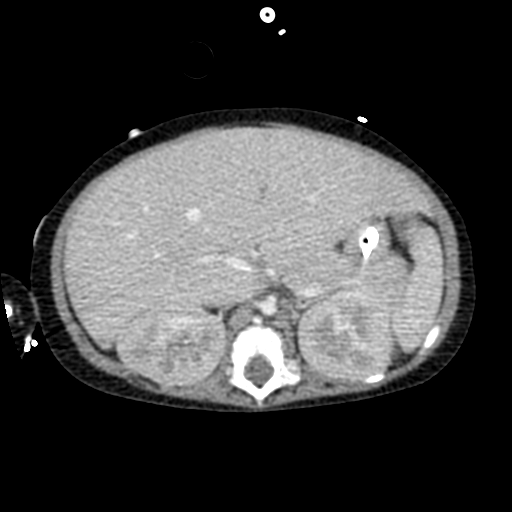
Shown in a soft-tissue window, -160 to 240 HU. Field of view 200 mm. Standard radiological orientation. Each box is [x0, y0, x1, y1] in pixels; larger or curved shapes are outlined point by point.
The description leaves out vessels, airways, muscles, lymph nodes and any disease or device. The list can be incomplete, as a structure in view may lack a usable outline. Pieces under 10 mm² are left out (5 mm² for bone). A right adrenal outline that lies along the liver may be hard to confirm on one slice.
Axial CT, female under 2 years old, IV contrast given.
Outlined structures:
Liver: outline 236,127 298,131 369,154 414,184 426,198 433,214 429,217 419,211 411,211 371,215 356,223 321,257 291,269 255,297 226,307 181,300 152,303 125,321 110,348 99,346 74,312 63,274 64,241 77,207 92,188 124,164 193,136
Right kidney: outline 163,303 197,306 223,323 223,354 205,378 186,384 159,383 138,373 119,358 116,343 123,327 140,312
Spinal canal: [244, 355, 273, 383]
Pancreas: outline 332,250 337,250 360,266 376,265 383,261 391,251 400,255 406,261 409,272 394,310 391,311 378,296 369,291 345,286 302,283 291,277 294,271 321,260
Left adrenal gland: [295, 294, 330, 308]
Left kidney: outline 350,290 369,293 386,306 392,349 386,371 356,379 340,379 324,375 306,363 298,347 297,328 305,310
Stomach: [343, 217, 390, 264]
Large intestine: outline 408,213 420,214 424,219 425,223 416,226 410,232 407,244 404,247 398,240 388,216
Spleen: outline 424,225 434,229 441,244 442,295 437,315 425,337 413,351 405,353 398,343 392,316 402,299 414,264 409,252 410,236 416,228
Bones: [6, 305, 11, 315]; outline 258,326 263,329 269,328 277,335 280,340 283,364 289,372 299,377 293,383 284,383 274,388 259,400 231,381 234,367 232,361 233,344 242,332 with a hole 256,352 265,355 274,368 271,378 260,389 243,376 244,365 248,358; [366, 374, 382, 382]; [424, 327, 438, 347]
Skin surface: outline 258,107 303,108 361,124 407,154 451,199 465,224 471,245 475,301 465,337 442,369 412,387 348,403 269,412 193,410 135,401 90,387 68,372 45,348 24,341 15,333 1,308 4,303 1,282 26,268 41,220 89,165 126,136 142,128 195,112